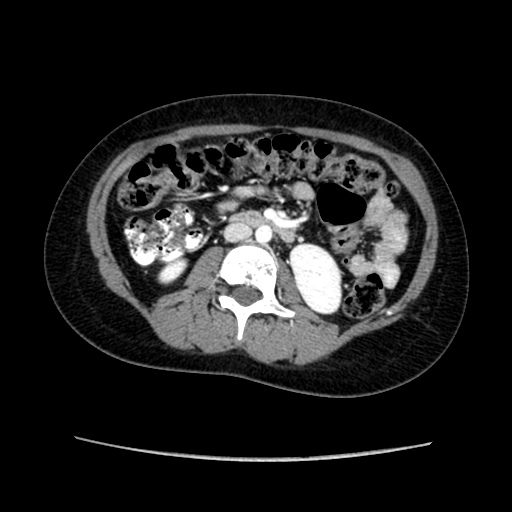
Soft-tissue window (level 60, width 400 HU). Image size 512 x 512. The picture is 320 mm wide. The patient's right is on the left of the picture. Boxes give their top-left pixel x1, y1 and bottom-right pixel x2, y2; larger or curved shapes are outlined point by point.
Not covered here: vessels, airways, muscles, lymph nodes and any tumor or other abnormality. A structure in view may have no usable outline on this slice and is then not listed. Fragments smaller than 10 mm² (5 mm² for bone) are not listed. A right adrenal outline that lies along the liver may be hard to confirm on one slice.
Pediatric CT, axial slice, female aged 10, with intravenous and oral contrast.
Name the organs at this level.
Large intestine, right kidney, small intestine, duodenum and left kidney.
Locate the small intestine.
Outline [261, 184, 268, 187, 269, 192, 267, 194, 252, 195, 246, 198, 236, 210, 230, 213, 222, 214, 216, 211, 215, 205, 219, 201, 228, 197, 230, 194, 229, 192, 233, 187, 253, 186]; outline [295, 180, 303, 181, 311, 187, 313, 190, 312, 200, 295, 199, 290, 195, 288, 191, 290, 185]; outline [375, 193, 386, 197, 395, 206, 396, 210, 407, 214, 409, 228, 407, 243, 404, 251, 395, 259, 400, 272, 397, 282, 391, 288, 385, 286, 384, 279, 377, 270, 369, 270, 355, 276, 349, 266, 351, 259, 357, 254, 370, 260, 373, 256, 373, 245, 381, 237, 380, 230, 377, 227, 366, 225, 363, 222]; 16.2 cm².
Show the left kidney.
Outline [300, 244, 319, 246, 331, 256, 338, 269, 340, 302, 336, 310, 331, 313, 320, 313, 310, 308, 297, 287, 290, 263, 290, 253, 294, 247]; 10.6 cm².
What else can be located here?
Large intestine: outline [281, 132, 298, 134, 313, 142, 326, 141, 337, 153, 350, 152, 369, 158, 383, 168, 388, 179, 399, 185, 399, 192, 394, 198, 387, 197, 378, 188, 366, 192, 368, 205, 357, 222, 359, 243, 349, 254, 349, 261, 344, 267, 341, 264, 343, 255, 332, 251, 329, 242, 332, 234, 318, 217, 315, 195, 321, 183, 305, 174, 264, 179, 252, 173, 235, 180, 230, 175, 230, 159, 226, 156, 221, 170, 208, 170, 199, 187, 193, 191, 169, 191, 154, 208, 143, 211, 129, 211, 118, 204, 117, 191, 129, 167, 143, 162, 159, 144, 222, 146, 231, 136, 252, 139]; outline [177, 201, 193, 210, 193, 224, 204, 234, 201, 244, 173, 259, 163, 262, 157, 259, 149, 264, 140, 265, 129, 252, 123, 233, 125, 220, 134, 215, 149, 223, 156, 211, 165, 206, 171, 206]; outline [369, 272, 376, 272, 382, 278, 386, 297, 385, 304, 380, 310, 363, 319, 353, 319, 345, 316, 342, 313, 342, 303, 345, 296, 350, 292, 354, 282, 363, 274]; 73.2 cm²
Right kidney: outline [177, 259, 185, 259, 187, 263, 185, 269, 171, 282, 162, 283, 159, 279, 160, 271, 166, 265]; 1.8 cm²
Duodenum: outline [246, 211, 258, 212, 277, 226, 291, 231, 293, 233, 293, 239, 289, 242, 285, 241, 277, 231, 267, 223, 261, 223, 254, 226, 245, 222, 230, 220, 233, 215]; 2.5 cm²
Bones: outline [241, 246, 252, 249, 260, 248, 272, 255, 276, 263, 273, 294, 282, 307, 294, 312, 294, 314, 288, 317, 273, 312, 251, 313, 246, 320, 242, 337, 238, 339, 236, 315, 229, 308, 221, 306, 220, 296, 231, 297, 243, 306, 251, 305, 263, 297, 261, 290, 253, 284, 246, 282, 230, 284, 219, 274, 224, 260]; x1=386 y1=309 x2=393 y2=315
Skin surface: outline [240, 93, 309, 96, 363, 108, 408, 132, 439, 168, 463, 223, 469, 258, 469, 286, 463, 317, 453, 339, 440, 357, 417, 377, 374, 395, 320, 397, 228, 375, 143, 367, 112, 357, 91, 345, 57, 309, 46, 282, 44, 239, 58, 196, 85, 156, 112, 130, 147, 110, 189, 98]